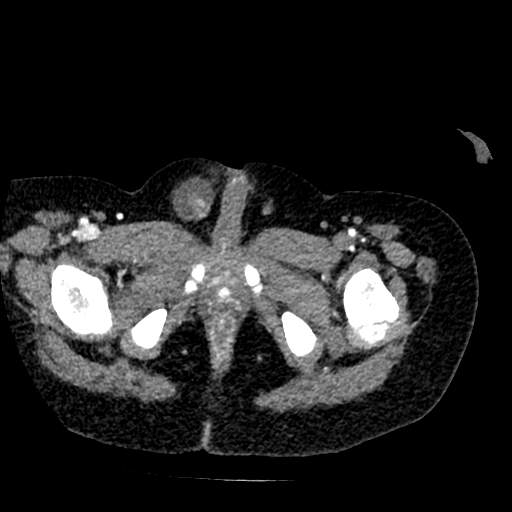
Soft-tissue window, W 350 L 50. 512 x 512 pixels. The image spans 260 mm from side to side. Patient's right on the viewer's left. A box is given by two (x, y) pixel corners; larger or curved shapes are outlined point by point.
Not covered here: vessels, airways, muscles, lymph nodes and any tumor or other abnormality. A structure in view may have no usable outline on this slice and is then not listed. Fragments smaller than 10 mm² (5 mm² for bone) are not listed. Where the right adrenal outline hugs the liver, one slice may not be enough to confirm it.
Pediatric CT, axial slice, boy aged 4, with intravenous contrast.
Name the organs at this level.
Right proximal femur, prostate, rectum and left proximal femur.
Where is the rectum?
At (209, 316)-(236, 369); about 2.9 cm² on this slice.
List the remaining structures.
- Right proximal femur: outline (61, 265) (70, 266) (95, 276) (99, 280) (110, 314) (110, 325) (107, 329) (98, 333) (81, 333) (69, 327) (59, 316) (52, 302) (51, 282) (55, 269); about 8.0 cm² on this slice
- Prostate: (203, 278)-(242, 314); about 3.1 cm² on this slice
- Left proximal femur: outline (364, 269) (370, 269) (380, 277) (398, 305) (397, 316) (386, 332) (377, 340) (366, 344) (357, 343) (353, 340) (353, 327) (346, 316) (343, 305) (343, 290) (346, 283) (355, 273); about 7.8 cm² on this slice
- Other bones: (131, 308)-(166, 348); (186, 280)-(196, 291); (192, 264)-(204, 281); (244, 265)-(261, 292); (281, 312)-(316, 355)
- Outer skin contour: outline (185, 158) (208, 158) (233, 165) (269, 163) (332, 192) (378, 190) (407, 194) (436, 205) (456, 222) (475, 260) (477, 307) (459, 365) (441, 398) (425, 415) (343, 451) (283, 459) (212, 457) (202, 453) (160, 454) (127, 449) (84, 437) (59, 418) (26, 367) (1, 300) (1, 211) (8, 194) (19, 180) (49, 175) (86, 176) (130, 188) (162, 167)